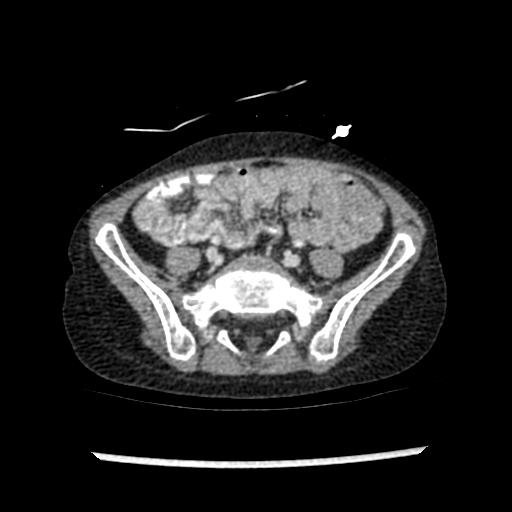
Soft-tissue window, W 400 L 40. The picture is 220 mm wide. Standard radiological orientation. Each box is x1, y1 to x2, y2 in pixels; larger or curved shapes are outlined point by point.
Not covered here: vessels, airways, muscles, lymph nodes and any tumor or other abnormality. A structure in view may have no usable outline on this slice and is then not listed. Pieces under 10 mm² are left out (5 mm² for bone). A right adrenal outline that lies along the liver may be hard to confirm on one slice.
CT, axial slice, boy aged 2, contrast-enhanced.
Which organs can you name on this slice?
Small intestine and large intestine.
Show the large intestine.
Outline [255, 221, 261, 221, 272, 224, 281, 222, 283, 224, 283, 233, 281, 235, 271, 235, 260, 232, 257, 235, 255, 243, 251, 246, 248, 246, 246, 242, 247, 231, 249, 226].
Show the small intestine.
Outline [238, 163, 250, 163, 255, 168, 278, 164, 314, 165, 350, 172, 384, 201, 383, 223, 372, 241, 343, 253, 300, 238, 293, 241, 285, 219, 252, 219, 244, 230, 243, 249, 227, 246, 217, 231, 195, 244, 163, 246, 132, 222, 132, 207, 156, 185, 187, 175, 217, 172].
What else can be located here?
Bones: outline [107, 223, 115, 227, 125, 252, 134, 265, 169, 298, 179, 322, 193, 338, 195, 342, 194, 352, 186, 360, 177, 359, 171, 355, 162, 321, 144, 289, 96, 242, 95, 239, 99, 231]; outline [238, 270, 277, 274, 286, 279, 291, 287, 319, 298, 321, 305, 310, 313, 309, 322, 303, 326, 298, 316, 287, 308, 261, 313, 233, 312, 221, 308, 208, 317, 205, 326, 200, 327, 195, 321, 195, 315, 184, 307, 184, 296, 193, 296, 207, 285, 214, 287, 218, 278]; x1=218 y1=330 x2=237 y2=351; x1=268 y1=331 x2=289 y2=354; outline [399, 233, 404, 233, 410, 237, 415, 249, 414, 252, 363, 294, 345, 321, 335, 355, 325, 360, 318, 360, 311, 353, 312, 340, 327, 323, 337, 302, 365, 281, 378, 268]
Skin surface: outline [254, 130, 285, 130, 338, 138, 391, 174, 420, 199, 433, 222, 446, 286, 445, 312, 434, 342, 415, 364, 393, 377, 276, 400, 232, 401, 176, 396, 121, 385, 95, 374, 74, 352, 63, 321, 69, 245, 79, 219, 107, 191, 173, 152, 211, 136]